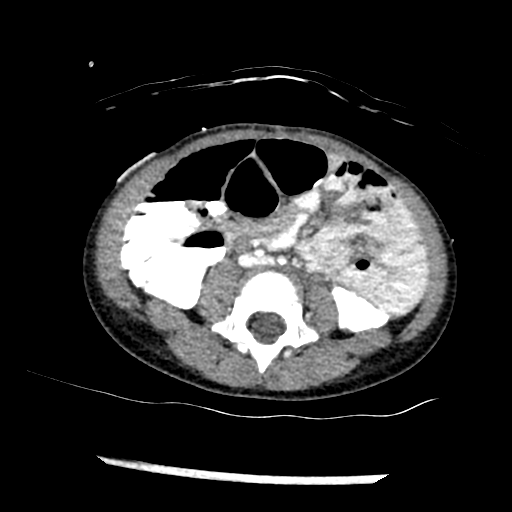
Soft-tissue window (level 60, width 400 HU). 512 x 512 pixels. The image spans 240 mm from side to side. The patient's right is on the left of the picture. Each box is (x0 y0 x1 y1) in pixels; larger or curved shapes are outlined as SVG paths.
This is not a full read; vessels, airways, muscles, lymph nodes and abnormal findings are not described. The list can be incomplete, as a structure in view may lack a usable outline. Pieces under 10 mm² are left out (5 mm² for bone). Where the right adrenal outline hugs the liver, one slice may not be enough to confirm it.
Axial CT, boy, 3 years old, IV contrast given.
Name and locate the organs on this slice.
- Large intestine: outline M266 136L292 138L321 146L328 158L323 180L302 193L286 197L279 209L265 218L240 215L227 206L216 220L225 239L226 253L204 272L194 307L179 308L141 291L121 266L120 245L126 222L145 191L174 161L192 150L235 138L253 137L257 141Z; (331 286 389 333)
- Small intestine: outline M329 149L360 160L386 178L410 207L426 238L431 260L429 282L418 305L401 318L392 320L385 309L353 290L318 273L307 272L293 251L272 252L257 246L238 255H227L226 237L218 220L227 211L251 220L274 216L286 199L305 194L322 183L328 175Z
- Bones: outline M264 272L281 274L291 282L297 301L301 305L302 320L318 337L298 347L284 345L261 372L249 349L245 352L240 351L236 342L213 331L212 326L223 321L232 312L235 299L241 294L246 283Z with a hole M258 310L274 311L285 320L286 330L271 345L258 343L245 327L249 315Z
- Skin surface: outline M238 124L314 130L344 138L402 174L431 203L453 246L456 290L445 328L432 348L413 366L371 387L324 399L272 401L235 397L195 387L147 365L121 347L100 323L86 294L82 260L88 230L110 189L138 160L202 130Z